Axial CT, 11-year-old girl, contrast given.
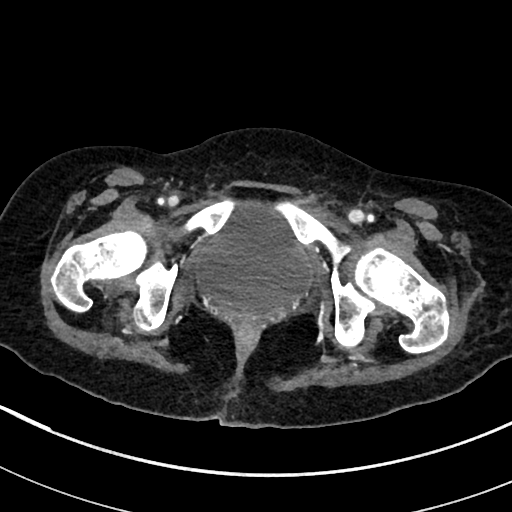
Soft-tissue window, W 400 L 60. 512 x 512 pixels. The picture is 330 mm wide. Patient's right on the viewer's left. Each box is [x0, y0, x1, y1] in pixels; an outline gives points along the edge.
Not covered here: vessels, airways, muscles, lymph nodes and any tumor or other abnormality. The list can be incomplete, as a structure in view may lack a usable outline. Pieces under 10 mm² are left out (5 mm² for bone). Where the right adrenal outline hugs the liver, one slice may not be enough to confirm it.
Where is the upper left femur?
Outline 376,249 386,250 405,262 430,286 443,294 448,315 448,332 445,340 437,347 422,352 411,352 403,348 398,337 412,332 413,320 372,297 357,284 355,268 360,257; area 21.7 cm².
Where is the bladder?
Outline 246,201 264,204 280,215 310,267 309,285 301,295 259,315 219,307 203,292 196,276 201,251 221,231 236,206; area 38.8 cm².
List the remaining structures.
Rectum: [237, 323, 257, 350]; area 1.8 cm²
Upper right femur: outline 121,232 134,232 145,242 146,255 141,265 122,276 86,281 82,285 82,290 92,300 92,305 86,311 78,312 65,306 57,297 51,283 54,270 64,253 72,246; area 17.8 cm²
Remaining bones: [134, 262, 177, 330]; outline 223,201 232,202 233,206 223,225 217,231 211,234 208,233 201,226 197,226 192,229 187,228 186,225 188,221 194,215 204,208; outline 286,203 303,210 317,220 333,236 339,248 349,248 339,260 337,267 339,282 342,286 350,283 361,296 374,305 374,308 364,318 363,335 355,345 345,346 335,337 336,308 331,285 334,256 319,239 304,244 297,238 288,219 277,208 277,206
Body surface (skin): outline 256,127 300,132 386,172 464,184 510,202 510,359 493,366 454,395 376,419 305,429 245,429 170,419 114,405 36,371 1,347 1,208 40,165 76,148 133,146 164,153 188,148 232,130